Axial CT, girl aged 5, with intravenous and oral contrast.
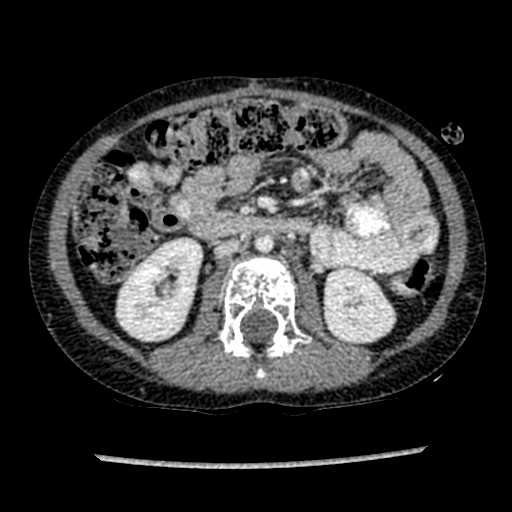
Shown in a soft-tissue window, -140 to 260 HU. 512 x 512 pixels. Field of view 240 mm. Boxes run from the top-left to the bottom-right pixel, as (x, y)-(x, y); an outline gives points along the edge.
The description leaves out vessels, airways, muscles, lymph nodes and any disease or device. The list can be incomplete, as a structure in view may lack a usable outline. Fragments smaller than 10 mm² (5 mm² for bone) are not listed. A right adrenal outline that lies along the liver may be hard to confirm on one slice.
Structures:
Duodenum: outline (224, 212) (233, 212) (261, 220) (306, 218) (310, 225) (304, 234) (278, 229) (264, 229) (209, 238) (196, 233) (195, 225) (198, 222); about 4.1 cm² on this slice
Small intestine: outline (241, 156) (259, 158) (258, 172) (253, 181) (211, 211) (184, 221) (174, 222) (161, 216) (146, 195) (126, 175) (130, 167) (143, 162) (162, 161) (185, 171) (196, 171); outline (361, 130) (390, 134) (407, 149) (435, 208) (438, 239) (434, 249) (421, 261) (393, 273) (377, 274) (355, 267) (321, 268) (313, 263) (308, 251) (311, 234) (337, 224) (348, 206) (363, 198) (372, 187) (374, 172) (367, 165) (348, 173) (334, 174) (315, 159) (350, 146); about 38.4 cm² on this slice
Large intestine: outline (121, 150) (129, 152) (130, 176) (142, 192) (161, 236) (126, 277) (107, 285) (93, 280) (82, 266) (72, 243) (69, 216) (76, 194) (93, 166) (103, 156); outline (232, 100) (288, 105) (331, 104) (344, 114) (347, 132) (339, 145) (327, 151) (294, 149) (228, 154) (194, 170) (179, 167) (157, 156) (146, 146) (145, 136) (153, 122) (185, 110); outline (419, 255) (429, 258) (432, 262) (434, 269) (433, 278) (430, 286) (423, 293) (415, 297) (403, 298) (393, 288) (394, 279); about 42.7 cm² on this slice
Right kidney: outline (187, 236) (200, 245) (202, 258) (193, 302) (185, 322) (174, 336) (164, 341) (149, 342) (132, 336) (119, 324) (115, 315) (116, 298) (122, 283) (154, 249); about 14.3 cm² on this slice
Left kidney: outline (339, 269) (360, 270) (380, 287) (394, 305) (397, 313) (395, 323) (382, 337) (366, 343) (353, 343) (337, 338) (330, 331) (324, 317) (322, 295) (328, 276) (333, 270); about 9.5 cm² on this slice
Skeleton: outline (261, 257) (275, 260) (284, 267) (294, 286) (293, 321) (311, 340) (308, 343) (297, 342) (293, 351) (284, 351) (280, 356) (269, 355) (278, 329) (278, 320) (263, 306) (262, 300) (254, 301) (239, 324) (241, 343) (248, 349) (248, 355) (236, 356) (232, 351) (225, 350) (220, 339) (226, 321) (226, 289) (237, 264); (258, 371)-(263, 376)
Outer skin contour: outline (208, 76) (311, 76) (336, 80) (383, 98) (445, 139) (467, 179) (477, 207) (485, 245) (486, 276) (473, 326) (451, 358) (432, 375) (389, 397) (359, 405) (319, 409) (264, 404) (184, 411) (148, 405) (102, 385) (81, 370) (56, 343) (36, 305) (28, 266) (31, 223) (49, 176) (83, 134) (121, 106) (168, 84)